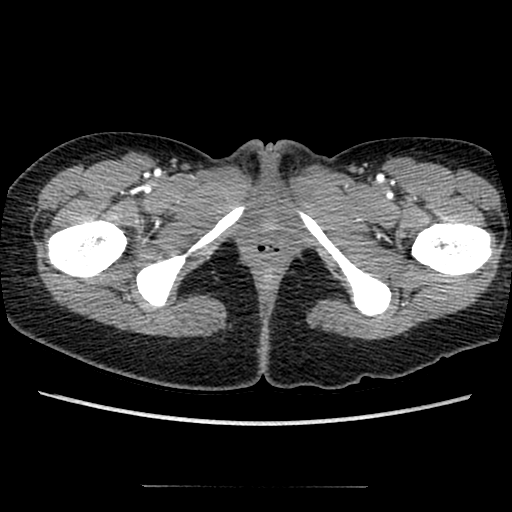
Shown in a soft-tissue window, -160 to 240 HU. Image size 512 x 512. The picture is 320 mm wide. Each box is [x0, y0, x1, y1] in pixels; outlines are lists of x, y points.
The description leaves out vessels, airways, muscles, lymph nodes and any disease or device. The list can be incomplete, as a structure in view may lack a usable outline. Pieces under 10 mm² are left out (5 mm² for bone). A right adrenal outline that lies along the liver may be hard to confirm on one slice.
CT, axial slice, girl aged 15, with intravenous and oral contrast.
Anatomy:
[{"structure": "right proximal femur", "location": ["outline 94,221 109,222 125,236 126,242 119,256 94,275 75,276 58,269 52,263 50,256 52,234"]},
{"structure": "left proximal femur", "location": ["outline 438,223 474,225 483,229 490,239 490,248 485,260 472,271 454,274 440,271 413,257 410,254 418,234 423,229"]},
{"structure": "other bones", "location": ["outline 174,256 184,256 184,262 175,276 165,302 162,305 153,305 146,300 138,290 136,278 145,267 167,260", "outline 238,207 242,208 241,214 231,225 208,243 201,247 191,250 191,248 201,238 213,229 224,216", "outline 302,214 310,217 334,246 352,264 364,273 383,283 389,289 389,303 382,312 368,315 363,313 356,306 352,288 344,272 332,255 308,229 301,216"]},
{"structure": "skin surface", "location": ["outline 100,132 153,134 183,142 211,156 226,155 251,141 291,140 326,155 372,140 405,136 451,138 479,146 493,163 510,214 510,298 497,335 486,345 396,379 369,379 342,389 281,388 258,383 228,391 193,391 137,381 98,369 26,337 11,323 1,297 1,214 10,188 27,168 50,150 74,138"]}]